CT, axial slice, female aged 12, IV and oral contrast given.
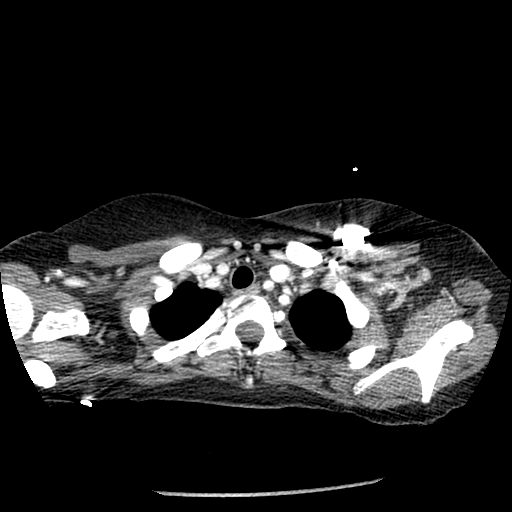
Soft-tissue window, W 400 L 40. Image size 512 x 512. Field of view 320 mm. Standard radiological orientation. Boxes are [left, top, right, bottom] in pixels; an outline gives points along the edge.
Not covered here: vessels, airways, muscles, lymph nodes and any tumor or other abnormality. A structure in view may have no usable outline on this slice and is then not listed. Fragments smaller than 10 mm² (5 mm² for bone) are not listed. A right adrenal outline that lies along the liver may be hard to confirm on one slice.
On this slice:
Spinal canal: [235, 320, 264, 342]
Right lung: [151, 283, 220, 338]
Left lung: outline 315,290 330,294 341,302 345,319 349,326 347,338 340,345 331,349 319,349 309,345 297,334 290,320 290,311 294,303
Esophagus: [239, 283, 259, 294]
Bones: [3, 285, 33, 338]; [25, 359, 55, 387]; [32, 309, 89, 341]; [129, 307, 148, 335]; outline 242,293 262,297 272,313 281,311 284,314 283,319 273,322 276,333 285,342 281,349 260,354 254,353 264,335 264,329 252,319 246,319 240,322 234,330 241,344 238,349 230,346 202,357 198,355 196,348 168,362 160,362 154,357 155,350 188,336 204,324 217,309 222,312 225,320 207,337 219,335 228,321 227,305; [154, 283, 172, 301]; [160, 243, 201, 272]; [282, 242, 322, 268]; outline 336,280 342,280 354,296 368,309 369,317 363,327 356,327 350,322 343,301 334,291 335,285 337,283 335,281; [349, 345, 376, 369]; outline 457,320 461,320 470,326 473,336 468,341 457,344 454,349 451,349 444,356 441,370 427,401 422,400 421,382 418,374 407,366 390,370 356,393 358,390 355,387 359,387 357,384 362,379 397,359 413,355 440,328
Skin surface: outline 148,192 180,196 236,216 257,216 301,204 342,198 367,198 395,204 459,228 477,242 510,280 510,297 499,333 475,386 454,410 432,423 416,426 382,425 346,413 293,407 255,409 168,400 50,402 37,388 24,365 1,300 1,246 26,234 57,228 118,198